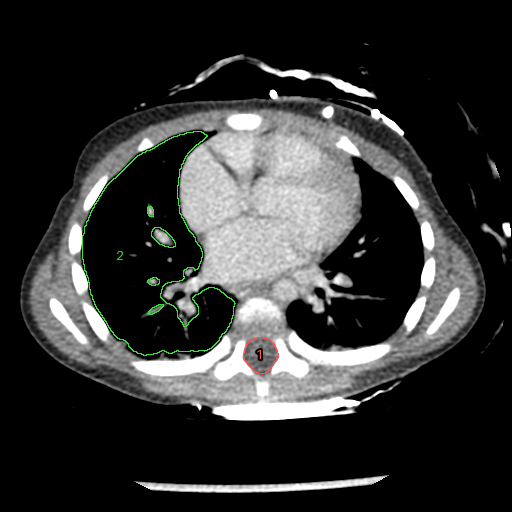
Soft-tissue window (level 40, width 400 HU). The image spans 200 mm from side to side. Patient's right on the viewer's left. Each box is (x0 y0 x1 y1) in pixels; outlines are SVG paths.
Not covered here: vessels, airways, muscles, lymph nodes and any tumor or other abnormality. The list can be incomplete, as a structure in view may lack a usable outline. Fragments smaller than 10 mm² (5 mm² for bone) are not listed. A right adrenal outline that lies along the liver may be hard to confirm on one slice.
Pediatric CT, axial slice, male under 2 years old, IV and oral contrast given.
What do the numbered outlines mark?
1: spinal canal
2: right lung
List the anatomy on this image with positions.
- Right lung: outline M193 131H201L207 136L187 154L181 165L177 197L179 212L200 246L202 257L197 269L188 267L183 271L182 280L166 283L160 296L176 308L184 326L198 313L192 297L208 287L219 289L234 301L233 315L226 331L207 350H177L172 353L162 350L143 355L113 334L94 304L82 259L84 226L106 185L137 155L173 136Z with a hole M155 227L164 230L175 245L160 244L151 235Z
- Heart: outline M258 129L293 132L320 142L340 155L357 178L358 214L338 242L308 263L258 281L230 285L211 283L204 278V253L182 210V170L189 155L212 136Z
- Spinal canal: (243 337 278 374)
- Esophagus: (245 282 270 295)
- Left lung: outline M357 161L392 183L411 210L421 238L419 285L401 322L384 338L362 343L317 342L299 334L289 323L287 311L292 303H302L330 324L333 321L329 311L332 300L352 296L348 290L354 285L353 280L342 270L332 269L327 260L363 215Z
- Skeleton: outline M52 298L57 300L62 305L73 324L86 339L85 343L80 342L53 314L50 307V300Z; (68 224 81 253); (72 263 87 293); (83 176 107 210); (83 303 108 340); outline M225 336L229 339L230 343L228 352L204 371L183 375L160 376L152 375L139 370L133 364V362L138 361H179L198 358L210 352L221 342Z; (138 138 152 150); outline M241 340H243L245 343L243 347L242 359L251 370L252 374L247 375L239 371L225 380L218 379L214 375V370L216 366L220 362L225 361L231 356L236 344Z; (227 114 261 130); (239 298 279 320); (256 381 269 397); outline M278 338H280L283 341L287 350L294 357L303 360L308 365V370L302 377H296L287 371H280L275 374L271 372L272 367L278 359V351L275 343V341Z; outline M292 332L312 348L322 352L356 350L381 344L389 346V349L380 357L365 363L353 365L313 363L292 349L288 340V337Z; (336 136 358 154); (394 177 418 208); (404 297 425 330); (421 222 434 249); (421 258 434 286); outline M455 288H457L459 291V297L455 307L437 329L433 333L428 334V328L440 312L450 293Z
- Outer skin contour: outline M281 96L318 98L354 108L382 121L409 141L429 169L443 205L471 245L483 272V306L467 334L401 380L383 383L354 395L314 401H280L265 395L244 403L217 406L196 402L167 405L140 399L86 377L46 352L32 336L22 316V279L60 199L72 184L78 158L88 142L102 129L142 106Z